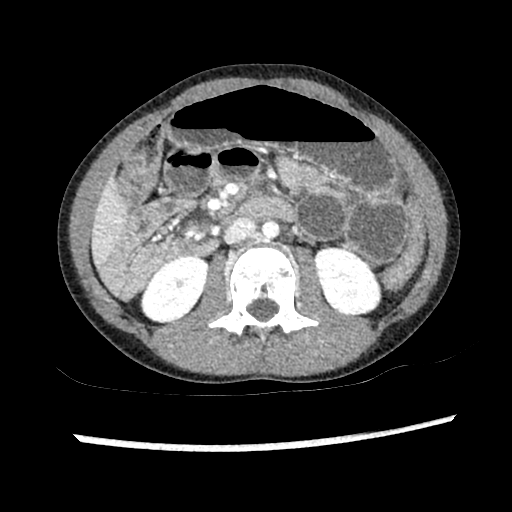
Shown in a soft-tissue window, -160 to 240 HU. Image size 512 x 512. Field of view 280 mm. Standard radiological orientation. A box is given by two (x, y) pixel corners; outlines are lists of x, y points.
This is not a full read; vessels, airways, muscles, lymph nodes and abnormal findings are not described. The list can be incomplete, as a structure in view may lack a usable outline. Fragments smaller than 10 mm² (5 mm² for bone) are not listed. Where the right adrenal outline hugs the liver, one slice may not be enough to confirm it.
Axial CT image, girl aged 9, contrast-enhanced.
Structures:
Spinal canal: (245, 297)-(280, 321). Liver at (91, 178)-(125, 265). The small intestine is at outline (258, 83) (282, 86) (335, 104) (361, 118) (380, 135) (393, 152) (403, 175) (407, 234) (401, 251) (387, 263) (370, 265) (341, 239) (319, 241) (303, 235) (292, 223) (271, 218) (257, 221) (248, 216) (238, 216) (238, 208) (248, 196) (250, 187) (242, 183) (223, 183) (204, 191) (149, 237) (155, 242) (181, 237) (196, 241) (216, 239) (218, 246) (206, 257) (191, 253) (173, 257) (153, 272) (133, 298) (121, 300) (104, 285) (98, 272) (122, 233) (126, 219) (139, 206) (172, 195) (163, 178) (170, 115) (199, 99). Large intestine: outline (160, 121) (164, 123) (163, 147) (156, 183) (149, 195) (128, 214) (116, 184) (122, 160) (132, 145); outline (409, 193) (414, 193) (419, 197) (425, 211) (426, 250) (424, 258) (414, 274) (397, 293) (393, 294) (382, 286) (379, 275) (401, 255) (406, 245) (410, 227) (410, 217) (406, 206) (406, 197). Right kidney: outline (189, 255) (198, 256) (207, 264) (206, 281) (198, 299) (183, 316) (175, 320) (156, 321) (151, 319) (141, 307) (142, 295) (149, 281) (167, 263). Left kidney at outline (330, 247) (342, 248) (354, 253) (373, 272) (379, 286) (380, 297) (376, 306) (370, 311) (360, 314) (344, 313) (335, 309) (327, 300) (322, 289) (315, 256) (320, 250). Skeleton at outline (258, 247) (270, 247) (285, 256) (296, 279) (294, 309) (301, 316) (315, 320) (318, 323) (316, 325) (286, 332) (279, 324) (263, 327) (246, 324) (239, 334) (221, 326) (209, 326) (232, 310) (233, 304) (228, 298) (228, 292) (236, 261) (249, 249) with a hole (256, 297) (272, 298) (279, 305) (279, 311) (267, 322) (259, 322) (246, 311) (246, 305). Outer skin contour: outline (254, 63) (316, 68) (373, 98) (430, 150) (443, 169) (455, 199) (459, 249) (453, 274) (438, 304) (398, 347) (364, 369) (339, 379) (318, 383) (255, 380) (204, 384) (164, 375) (134, 361) (107, 340) (79, 309) (62, 274) (58, 255) (60, 207) (70, 179) (92, 147) (121, 119) (174, 84) (212, 68).